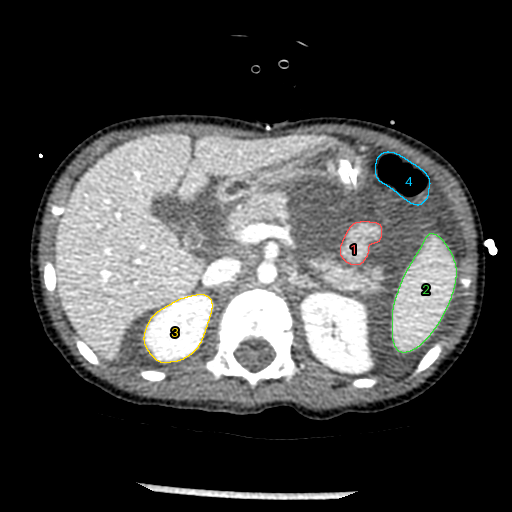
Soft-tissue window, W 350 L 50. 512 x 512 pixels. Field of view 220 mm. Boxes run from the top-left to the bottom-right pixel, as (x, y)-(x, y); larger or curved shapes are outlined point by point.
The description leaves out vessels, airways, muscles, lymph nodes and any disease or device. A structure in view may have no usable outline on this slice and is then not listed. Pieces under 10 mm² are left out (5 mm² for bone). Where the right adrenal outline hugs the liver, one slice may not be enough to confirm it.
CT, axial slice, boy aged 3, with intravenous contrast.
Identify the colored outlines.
1: small intestine
2: spleen
3: right kidney
4: large intestine
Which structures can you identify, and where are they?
Liver at outline (178, 133) (188, 136) (192, 155) (197, 139) (204, 136) (259, 139) (317, 134) (333, 139) (251, 171) (212, 175) (205, 187) (190, 200) (184, 200) (172, 191) (155, 196) (150, 202) (149, 212) (176, 235) (189, 254) (203, 262) (201, 272) (191, 291) (132, 320) (125, 328) (117, 357) (106, 359) (79, 335) (60, 299) (55, 253) (58, 226) (78, 180) (104, 155) (141, 137). Right kidney: outline (196, 294) (208, 296) (212, 303) (209, 320) (198, 347) (191, 354) (177, 361) (160, 362) (156, 360) (147, 350) (143, 339) (150, 318) (172, 302). Gallbladder at (184, 231)-(201, 249). Duodenum at (214, 175)-(257, 202). Pancreas: outline (272, 190) (283, 191) (289, 195) (286, 203) (289, 215) (288, 218) (284, 221) (270, 218) (257, 219) (242, 225) (238, 229) (236, 237) (233, 239) (229, 238) (225, 231) (225, 222) (228, 216) (233, 211) (240, 209) (251, 196); (307, 254)-(383, 294). The spinal canal is at (235, 338)-(273, 369). Stomach at outline (329, 141) (348, 144) (365, 160) (367, 176) (359, 194) (346, 193) (329, 181) (316, 177) (298, 177) (269, 186) (264, 186) (259, 182) (257, 177) (262, 172). Left adrenal gland: (298, 275)-(321, 288). Left kidney at outline (313, 292) (340, 294) (364, 305) (367, 345) (373, 363) (369, 370) (358, 374) (342, 373) (327, 367) (311, 353) (300, 305) (303, 299). Small intestine: (340, 221)-(381, 264). The large intestine is at (375, 151)-(430, 205). Spleen: outline (429, 233) (439, 236) (450, 250) (456, 267) (455, 284) (449, 303) (430, 335) (416, 348) (401, 352) (396, 349) (392, 340) (393, 304) (407, 268). Bones: (44, 264)-(56, 290); (77, 341)-(97, 363); (142, 371)-(164, 381); outline (254, 290) (273, 293) (285, 302) (291, 318) (288, 330) (292, 335) (289, 354) (294, 368) (290, 375) (260, 378) (252, 384) (240, 375) (221, 373) (216, 376) (207, 364) (219, 351) (221, 321) (228, 305) (238, 295) with a hole (249, 335) (263, 336) (276, 352) (274, 360) (257, 373) (244, 369) (232, 353) (238, 343); (354, 379)-(374, 387); (418, 346)-(440, 371); (464, 280)-(469, 287). Skin surface: outline (166, 114) (268, 121) (321, 115) (354, 118) (393, 128) (442, 156) (465, 183) (489, 246) (479, 317) (466, 346) (450, 368) (428, 389) (403, 404) (382, 411) (330, 419) (313, 419) (286, 409) (226, 414) (141, 405) (114, 397) (81, 377) (48, 337) (34, 303) (30, 246) (38, 205) (54, 171) (86, 138) (123, 120).